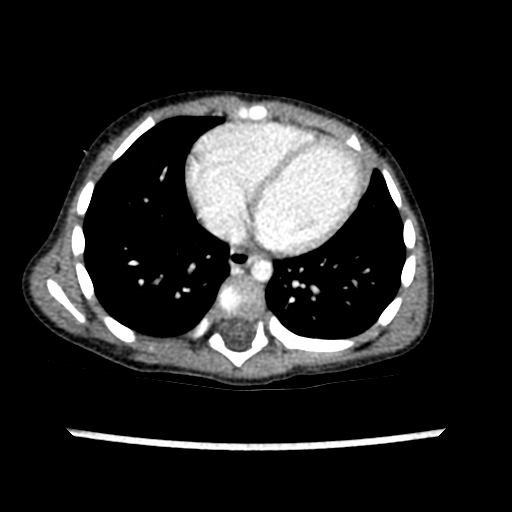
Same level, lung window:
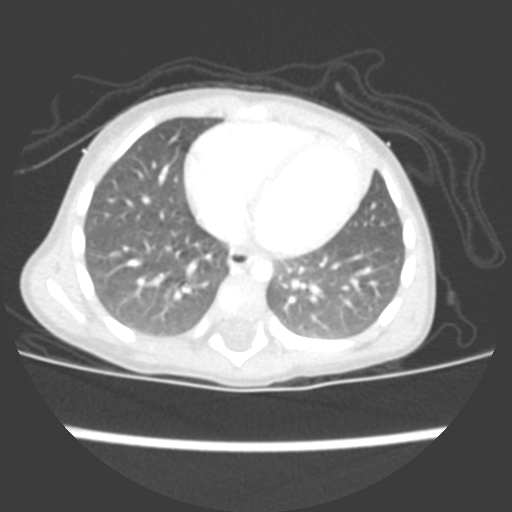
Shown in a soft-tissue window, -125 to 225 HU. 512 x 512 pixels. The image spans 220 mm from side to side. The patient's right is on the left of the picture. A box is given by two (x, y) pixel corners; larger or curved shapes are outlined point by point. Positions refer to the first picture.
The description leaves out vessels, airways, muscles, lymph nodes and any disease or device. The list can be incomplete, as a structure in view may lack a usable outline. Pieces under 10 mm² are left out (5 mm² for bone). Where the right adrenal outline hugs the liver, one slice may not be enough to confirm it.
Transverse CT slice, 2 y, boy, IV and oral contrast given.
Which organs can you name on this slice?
Vertebral canal, right lung, left lung, heart and esophagus.
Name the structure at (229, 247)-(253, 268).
Esophagus.
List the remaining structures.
Vertebral canal: (223, 319)-(253, 346)
Right lung: outline (180, 116) (221, 119) (192, 144) (185, 159) (183, 177) (186, 197) (196, 221) (228, 249) (229, 271) (212, 304) (195, 325) (178, 334) (155, 335) (121, 323) (98, 299) (84, 258) (84, 220) (94, 189) (109, 167) (144, 133) (164, 120); area 40.0 cm²
Left lung: outline (375, 171) (383, 179) (401, 222) (404, 254) (395, 293) (377, 317) (357, 333) (318, 333) (301, 325) (288, 325) (268, 305) (268, 285) (275, 278) (283, 288) (290, 290) (283, 307) (285, 310) (296, 302) (299, 291) (307, 290) (307, 297) (313, 303) (324, 296) (314, 281) (305, 281) (301, 277) (306, 269) (301, 260) (329, 241) (348, 221) (368, 190) with a hole (368, 266) (372, 270) (357, 277) (359, 289) (356, 290) (349, 278); area 20.5 cm²
Heart: outline (238, 121) (294, 126) (339, 142) (358, 157) (362, 179) (355, 206) (344, 222) (319, 244) (293, 254) (247, 249) (217, 237) (198, 219) (185, 184) (188, 154) (208, 131); area 34.7 cm²
Bone: outline (48, 280) (52, 280) (60, 287) (69, 302) (83, 316) (83, 321) (80, 321) (50, 293) (47, 285); (71, 226)-(84, 254); (76, 264)-(92, 298); (77, 182)-(93, 213); (104, 317)-(133, 341); outline (149, 117) (152, 119) (153, 124) (140, 134) (119, 156) (114, 159) (114, 153) (125, 139); (193, 320)-(207, 337); outline (260, 322) (262, 325) (263, 334) (267, 342) (265, 345) (238, 366) (227, 356) (212, 347) (209, 341) (215, 334) (217, 334) (219, 335) (224, 346) (228, 350) (233, 352) (245, 352) (252, 347) (252, 342) (256, 336) (258, 325); (221, 287)-(240, 310); (239, 106)-(266, 119); outline (272, 317) (274, 317) (284, 328) (297, 336) (321, 340) (345, 340) (350, 341) (352, 343) (341, 350) (331, 352) (316, 352) (298, 348) (289, 348) (271, 332) (270, 320); (347, 135)-(359, 150); (379, 298)-(401, 325); (383, 170)-(401, 206); (401, 256)-(415, 286); (404, 220)-(415, 247)
Body surface (skin): outline (209, 89) (273, 94) (309, 102) (356, 122) (386, 147) (417, 203) (432, 255) (434, 292) (431, 318) (424, 335) (410, 350) (387, 361) (350, 371) (256, 387) (235, 387) (117, 365) (63, 339) (34, 314) (23, 290) (25, 270) (52, 228) (78, 167) (94, 140) (114, 120) (142, 104) (173, 94)